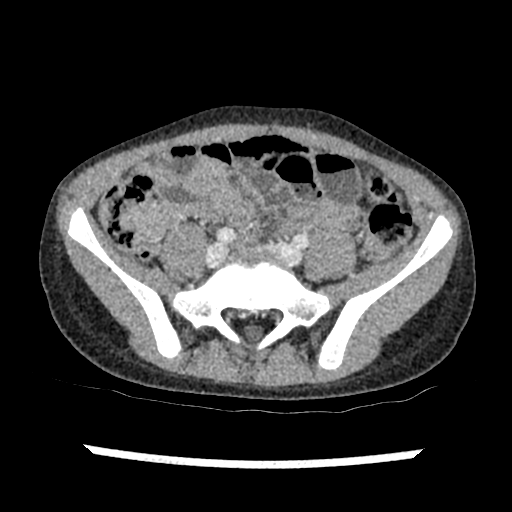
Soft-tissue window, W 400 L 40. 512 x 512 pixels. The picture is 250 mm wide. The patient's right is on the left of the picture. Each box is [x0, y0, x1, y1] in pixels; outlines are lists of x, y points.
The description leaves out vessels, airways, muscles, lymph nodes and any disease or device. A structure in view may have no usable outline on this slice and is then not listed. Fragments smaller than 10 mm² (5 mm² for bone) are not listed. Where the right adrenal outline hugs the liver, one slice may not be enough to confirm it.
Pediatric CT, axial slice, female aged 4, IV contrast given.
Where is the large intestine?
Outline 131,171 147,172 155,177 158,184 153,195 137,208 132,216 136,230 144,238 160,244 157,257 150,263 135,259 116,248 106,236 97,217 98,200 102,193 116,179; outline 368,168 373,168 386,176 402,191 414,223 411,239 390,257 379,262 366,257 362,251 360,239 362,222 368,207 364,187 364,173.
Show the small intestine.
Outline 272,132 317,150 347,156 356,162 363,190 362,222 356,233 312,228 279,235 260,246 245,247 239,244 233,227 210,225 198,217 177,221 161,239 156,240 147,238 137,228 135,213 152,199 159,188 159,180 153,173 135,169 139,163 168,146 222,142.
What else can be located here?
Skeleton: outline 78,208 82,209 95,238 107,256 122,271 152,289 159,297 180,345 180,349 173,357 167,357 159,352 145,310 121,278 93,252 68,233 72,214; outline 263,262 285,270 307,290 324,295 329,308 310,325 298,324 259,348 263,339 283,319 280,309 223,308 220,315 237,336 239,340 236,342 213,325 196,327 173,305 177,293 201,287 228,265 253,268; outline 438,216 443,216 449,222 452,230 449,239 426,262 369,305 357,320 348,338 341,363 334,369 322,367 319,364 322,346 346,303 351,298 368,292 397,275 416,254
Outer skin contour: outline 229,105 300,107 333,114 419,162 455,192 463,205 471,232 475,294 459,338 432,369 406,383 348,397 300,402 238,399 164,391 125,381 94,365 63,335 50,311 39,263 46,213 59,184 78,165 112,146 191,114